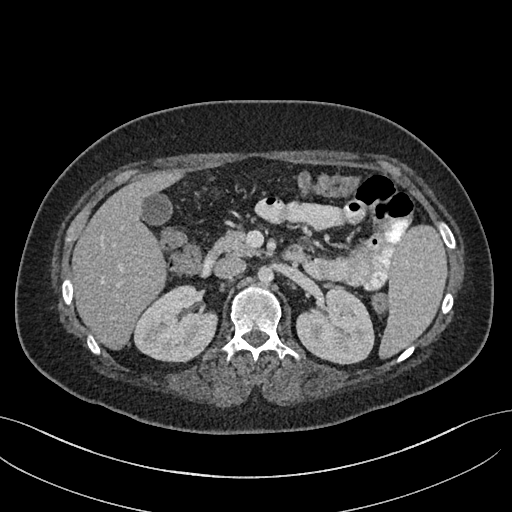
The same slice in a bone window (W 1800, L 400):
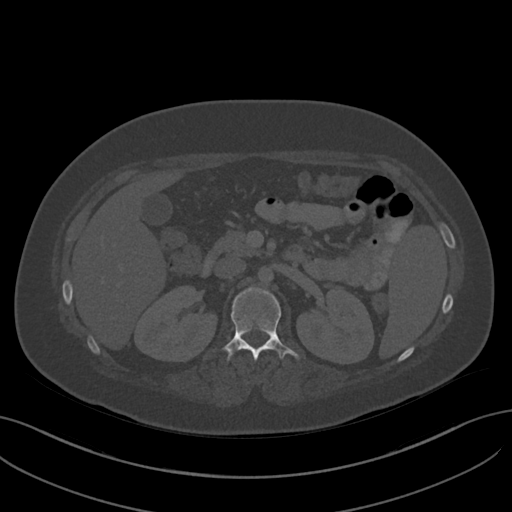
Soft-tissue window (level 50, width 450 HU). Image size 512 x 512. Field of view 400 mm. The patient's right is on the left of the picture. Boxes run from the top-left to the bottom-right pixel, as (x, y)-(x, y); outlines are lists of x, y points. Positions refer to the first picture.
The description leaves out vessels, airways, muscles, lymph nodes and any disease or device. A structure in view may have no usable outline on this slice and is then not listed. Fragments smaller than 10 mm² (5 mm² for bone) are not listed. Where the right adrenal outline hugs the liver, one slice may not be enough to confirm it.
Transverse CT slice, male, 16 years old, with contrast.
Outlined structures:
Vertebral canal: (247, 331)-(263, 344)
Liver: outline (175, 171) (181, 171) (183, 175) (159, 191) (142, 194) (137, 203) (139, 219) (156, 239) (165, 262) (164, 285) (138, 316) (126, 343) (118, 350) (111, 349) (94, 335) (78, 313) (72, 272) (74, 249) (96, 212) (112, 194) (140, 180)
Gallbladder: (139, 193)-(172, 225)
Spleen: outline (421, 225) (431, 226) (443, 244) (447, 264) (443, 293) (432, 320) (423, 331) (404, 348) (383, 358) (379, 349) (389, 318) (390, 262) (406, 233)
Pancreas: (220, 229)-(245, 244)
Duodenum: outline (218, 240) (225, 246) (233, 241) (241, 242) (247, 246) (254, 248) (255, 253) (252, 255) (245, 255) (235, 250) (223, 252) (214, 261) (211, 273) (206, 277) (202, 277) (201, 271) (204, 260) (211, 248)
Small bowel: outline (372, 173) (389, 176) (414, 202) (413, 219) (389, 259) (384, 285) (376, 291) (338, 281) (317, 280) (295, 259) (285, 260) (281, 256) (283, 249) (291, 244) (299, 245) (315, 258) (345, 256) (371, 235) (373, 218) (370, 214) (358, 224) (346, 223) (316, 231) (309, 223) (289, 220) (272, 223) (254, 211) (256, 203) (269, 195) (280, 197) (284, 203) (311, 202) (340, 208)
Large bowel: (160, 225)-(202, 276); (211, 188)-(222, 198); (297, 170)-(361, 199); (370, 292)-(388, 316)
Right kidney: outline (181, 285) (193, 286) (196, 296) (194, 302) (184, 307) (176, 319) (179, 321) (183, 316) (192, 313) (214, 313) (217, 318) (215, 331) (207, 345) (187, 361) (155, 359) (135, 345) (135, 326) (150, 306) (167, 292)
Left kidney: outline (332, 289) (351, 293) (363, 304) (369, 315) (373, 329) (373, 343) (369, 354) (362, 360) (343, 364) (323, 359) (309, 351) (298, 336) (296, 319) (300, 314) (312, 312) (325, 318) (330, 317) (326, 294)
Bone: (62, 280)-(72, 303); (88, 336)-(99, 352); outline (249, 287) (266, 290) (277, 300) (281, 314) (275, 331) (281, 343) (295, 352) (297, 357) (289, 353) (280, 357) (274, 349) (267, 349) (262, 350) (255, 360) (248, 349) (238, 349) (228, 359) (228, 352) (223, 348) (233, 338) (235, 333) (236, 327) (231, 317) (233, 301) (238, 294) with a hole (252, 327) (258, 327) (270, 337) (257, 348) (251, 346) (241, 337) (243, 333); (398, 347)-(413, 361); outline (442, 224) (444, 224) (448, 228) (453, 236) (453, 247) (449, 247) (444, 241) (439, 229); (442, 294)-(453, 312)
Body surface (skin): outline (217, 100) (310, 100) (366, 110) (416, 136) (447, 165) (475, 209) (493, 270) (493, 311) (489, 332) (468, 365) (426, 393) (330, 427) (236, 435) (181, 433) (146, 425) (73, 395) (36, 368) (18, 337) (14, 298) (28, 233) (52, 185) (89, 146) (115, 128) (159, 110)